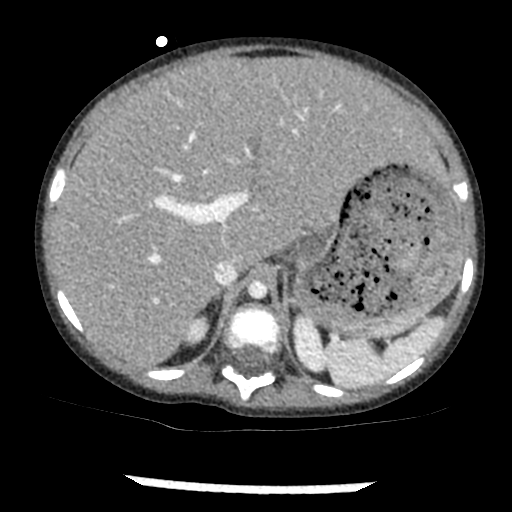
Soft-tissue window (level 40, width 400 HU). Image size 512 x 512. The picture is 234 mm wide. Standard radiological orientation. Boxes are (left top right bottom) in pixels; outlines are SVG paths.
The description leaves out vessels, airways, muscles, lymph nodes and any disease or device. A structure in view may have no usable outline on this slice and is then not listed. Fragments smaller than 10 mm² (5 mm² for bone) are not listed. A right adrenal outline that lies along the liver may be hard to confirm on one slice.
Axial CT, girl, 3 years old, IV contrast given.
Anatomy:
| Label | Position |
|---|---|
| Liver | outline M232 56L316 57L379 80L399 94L419 116L437 147L451 186L424 167L398 158L385 159L364 168L340 190L331 221L324 228L245 269L216 291L185 323L177 346L165 359L150 367H138L109 352L76 315L52 266V219L80 151L118 104L149 80L178 66Z; 145.5 cm² |
| Right kidney | (182 315 210 348); 1.4 cm² |
| Right adrenal gland | (212 293 220 313) |
| Left adrenal gland | (282 270 296 328) |
| Stomach | outline M388 161H400L424 170L455 196L461 217L462 270L448 294L408 329L388 337L351 336L327 329L303 312L292 289L296 264L300 258L315 253L327 240L345 188L365 171Z; 45.3 cm² |
| Left kidney | (293 312 326 373); 3.1 cm² |
| Spleen | outline M437 315L444 318L439 333L424 351L402 368L376 382L355 388L340 387L333 381L325 351L329 343L351 339L364 340L381 355L390 343Z; 8.5 cm² |
| Bones | (50 170 64 201); (58 291 81 330); (148 369 183 380); outline M228 366L231 367L234 373L241 375L246 379L252 377H259L267 373H270L273 377V381L267 385L255 388L244 399L240 394L238 386L222 373L223 369Z; (231 310 277 345); (314 384 342 396); outline M418 358H422V362L413 372L396 382H387L397 372Z; (454 182 467 199); (462 259 473 291) |
| Skin surface | outline M242 36L293 37L327 42L385 63L414 83L439 108L457 134L473 169L481 197L485 232L483 280L474 311L458 343L431 376L405 395L375 409L338 417L258 419L205 405L144 399L114 385L85 364L60 335L46 306L36 266V208L46 168L70 123L102 90L148 59L161 56L178 45Z |